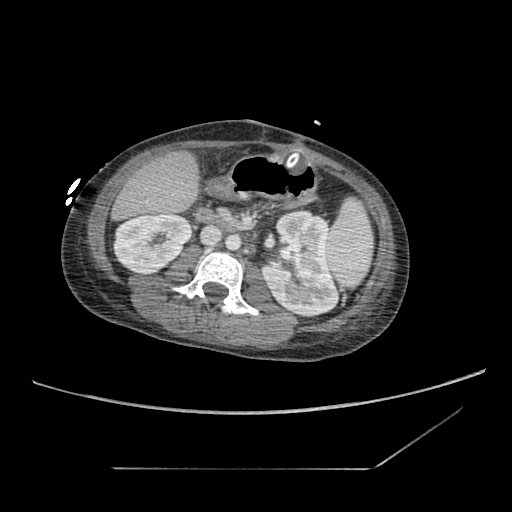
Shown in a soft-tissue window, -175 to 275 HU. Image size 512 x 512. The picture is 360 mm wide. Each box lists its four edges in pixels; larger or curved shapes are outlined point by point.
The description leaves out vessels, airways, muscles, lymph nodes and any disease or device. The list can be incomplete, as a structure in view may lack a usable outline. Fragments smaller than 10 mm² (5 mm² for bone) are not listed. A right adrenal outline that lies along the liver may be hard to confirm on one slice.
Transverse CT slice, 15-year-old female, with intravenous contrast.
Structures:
Liver at outline (176, 150) (187, 150) (196, 159) (199, 190) (194, 202) (180, 212) (145, 211) (124, 219) (113, 220) (111, 218) (113, 204) (130, 177) (152, 160). Spleen at outline (350, 195) (359, 198) (363, 204) (373, 236) (373, 256) (369, 270) (363, 280) (351, 290) (343, 288) (336, 281) (326, 259) (328, 235) (343, 200). The stomach is at outline (290, 149) (302, 150) (315, 165) (318, 182) (311, 194) (290, 200) (273, 201) (263, 196) (226, 200) (210, 193) (210, 182) (226, 174) (238, 160) (250, 155). Pancreas at left=216, top=207, right=233, bottom=220. Duodenum: outline (201, 207) (213, 210) (238, 231) (230, 233) (214, 224) (201, 223) (194, 216) (196, 211). Small intestine: outline (313, 194) (316, 194) (318, 198) (311, 203) (286, 210) (280, 209) (280, 206) (283, 203) (297, 201). Right kidney: outline (147, 214) (178, 215) (189, 223) (191, 234) (182, 245) (181, 251) (171, 261) (157, 271) (142, 273) (124, 266) (116, 257) (113, 246) (115, 232) (121, 224). Left kidney at outline (297, 210) (317, 216) (327, 225) (324, 253) (337, 291) (337, 301) (331, 309) (317, 315) (297, 314) (283, 307) (271, 293) (262, 275) (262, 268) (267, 265) (280, 265) (293, 271) (293, 252) (278, 234) (276, 223) (284, 215). Skeleton: outline (211, 253) (227, 254) (241, 265) (242, 277) (239, 292) (241, 298) (249, 306) (257, 310) (256, 315) (249, 312) (234, 313) (224, 311) (223, 306) (225, 304) (223, 300) (227, 297) (229, 289) (218, 281) (209, 280) (202, 285) (203, 297) (196, 294) (189, 298) (185, 293) (174, 289) (189, 284) (195, 277) (197, 268) (203, 257). Outer skin contour at outline (221, 120) (252, 120) (317, 140) (364, 166) (388, 191) (405, 227) (409, 272) (395, 316) (374, 339) (344, 355) (318, 361) (254, 359) (165, 341) (113, 323) (87, 309) (73, 294) (62, 268) (62, 238) (71, 208) (86, 183) (106, 163) (139, 142) (180, 128).